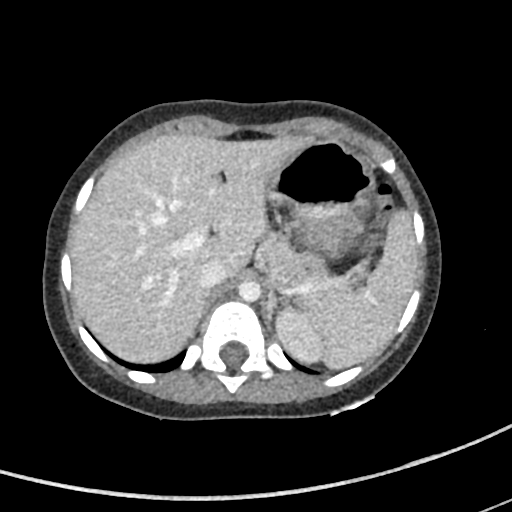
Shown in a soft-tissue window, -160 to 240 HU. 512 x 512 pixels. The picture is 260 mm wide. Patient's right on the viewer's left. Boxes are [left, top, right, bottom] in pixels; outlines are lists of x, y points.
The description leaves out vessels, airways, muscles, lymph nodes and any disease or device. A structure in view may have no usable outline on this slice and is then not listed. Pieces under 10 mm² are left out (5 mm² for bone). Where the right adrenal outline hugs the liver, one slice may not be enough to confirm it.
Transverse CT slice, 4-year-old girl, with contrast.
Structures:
Spinal canal at [219, 341, 247, 370]. Right lung at [143, 357, 181, 371]. Liver at outline 172,134 230,143 288,137 315,138 282,159 268,176 262,193 263,224 245,264 235,273 229,273 218,260 208,262 201,269 199,284 207,290 205,302 181,347 158,361 135,362 104,345 82,317 74,291 73,240 90,197 109,169 140,145. Spleen at outline 399,210 409,214 416,244 413,283 399,322 387,343 372,356 354,365 331,369 324,362 325,348 320,333 293,299 319,292 364,287 382,258 390,217. Stomach at outline 323,139 337,140 355,151 369,166 374,180 373,204 367,227 351,250 338,258 300,245 292,232 289,209 285,205 274,207 265,195 270,176 285,159. Pancreas at outline 269,232 277,234 298,253 325,269 329,274 328,277 316,285 300,282 287,288 280,287 267,272 260,259 264,241. Large intestine: outline 380,181 390,183 394,192 394,209 390,213 387,221 384,246 375,252 359,255 355,252 355,250 370,225 374,210 376,188 378,182. The left adrenal gland is at [267, 290, 276, 321]. Left kidney at [275, 307, 323, 364]. The bones are at [61, 255, 71, 289]; [76, 179, 93, 210]; outline 80,327 83,328 97,344 105,356 106,360 99,358 85,344 79,332; [128, 371, 154, 383]; outline 228,302 244,304 255,314 263,337 265,364 271,374 268,377 263,376 264,371 245,372 241,368 249,357 249,350 244,343 236,339 228,340 218,350 218,355 225,366 223,371 208,369 199,357 191,367 182,368 190,346 196,345 203,350 203,339 212,314 217,308; [218, 375, 246, 392]; [267, 344, 291, 369]; [326, 367, 361, 386]; [382, 159, 394, 172]; [397, 291, 419, 331]; [414, 213, 423, 242]. Skin surface at outline 181,100 314,100 335,104 380,127 410,162 437,221 441,247 439,291 431,320 417,349 402,370 365,403 343,413 305,418 163,419 134,411 94,393 78,380 64,361 50,332 42,295 46,234 56,201 79,164 116,125 150,106.